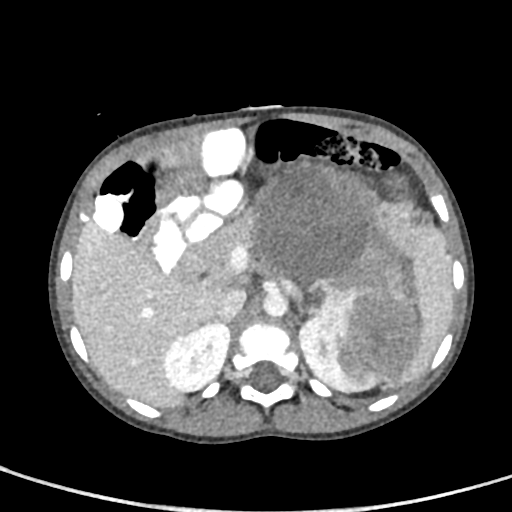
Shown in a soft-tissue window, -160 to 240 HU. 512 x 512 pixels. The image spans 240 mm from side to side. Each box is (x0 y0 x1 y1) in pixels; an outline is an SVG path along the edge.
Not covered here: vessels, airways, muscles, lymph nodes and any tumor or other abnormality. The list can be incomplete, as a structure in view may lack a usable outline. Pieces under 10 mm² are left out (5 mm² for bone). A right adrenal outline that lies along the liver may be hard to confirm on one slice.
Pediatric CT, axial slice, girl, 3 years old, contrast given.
On this slice:
Liver: outline M89 222L121 235L156 271L170 280L218 288L222 292L213 320L175 336L163 352V378L185 398L184 403L177 407L161 408L120 393L102 375L88 353L74 308L73 276L78 243Z. Large intestine at outline M133 158L156 160L161 168L155 185L157 210L135 242L117 231L102 227L92 218V201L96 186L115 167Z; outline M272 117L310 122L372 140L398 152L401 162L372 173L314 159H297L282 164L263 162L254 155V131L260 122Z. Small intestine at outline M225 127L239 128L246 138L243 159L233 175L244 187L243 197L224 224L206 238L191 241L185 246L167 276L135 245L159 207L157 186L162 164L143 153Z. Right kidney: outline M212 323L223 324L230 332L229 348L218 375L210 384L196 391L184 392L174 388L166 380L163 371V358L169 344L178 337Z. Duodenum: outline M196 242H201L199 254L202 257L218 266L224 268L227 267L233 272V279L227 287L195 285L175 280L170 276L171 271L179 261L186 248Z. Pancreas: outline M250 206L251 221L249 247L247 248L240 243L234 245L225 265H220L203 256L200 251L205 241L212 234L242 214Z; outline M383 200L397 203L410 200L413 201L409 220L412 224L422 227L417 237L413 258L388 239L381 231L377 221V209L378 205Z. The stomach is at (249 158 273 179); outline M397 169L401 170L407 176L412 187L410 197L400 201L388 198L384 194L381 185L382 175Z. Spinal canal at outline M260 361L274 364L280 372L281 379L279 383L273 390L269 392H262L254 388L251 384L252 369L254 365Z. The left kidney is at outline M295 161L330 164L366 177L377 196L374 218L379 232L412 263L421 321L417 350L400 376L358 393L338 391L318 379L308 367L300 348L298 330L319 313L321 297L305 290L290 277L259 272L251 255L252 220L258 192L269 177Z. Left adrenal gland at (289 284 303 311). Spleen: outline M428 223L440 230L449 251L451 312L443 337L427 367L418 376L398 383V379L409 369L422 340L423 322L416 284L415 261L420 236Z. Skeleton: (60 252 72 280); (71 327 87 360); (127 399 159 417); (202 382 218 397); outline M255 324L273 326L286 334L289 343L284 352L286 354L292 352L297 357V363L291 371H287L270 359L258 360L240 370L235 366L233 361L234 357L237 354L241 356L246 355L240 342V338L245 330Z; outline M282 384H287L292 388L291 396L288 398L275 401L268 406H265L252 399H245L241 394L242 388L247 385L261 393L268 394L277 389Z; (310 379 330 396); (369 395 397 411); (431 195 448 221); (432 334 451 367); (453 261 463 288). Outer skin contour: outline M254 106L339 108L368 114L396 126L408 134L441 171L461 211L469 237L475 280L473 307L465 340L453 366L412 409L349 439L308 441L264 436L225 445H196L146 431L111 413L86 390L72 370L54 329L48 299L50 253L64 207L88 165L109 144L143 126L184 116Z.